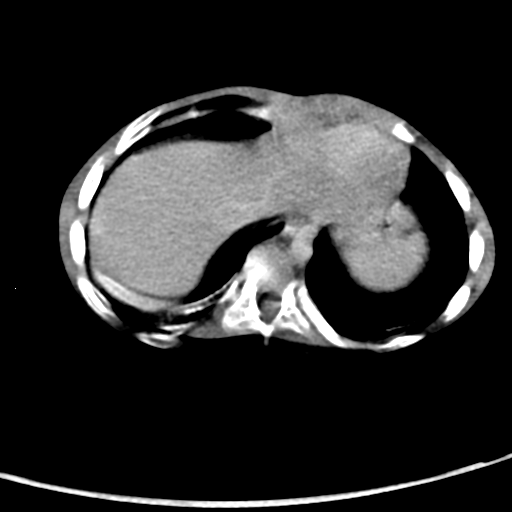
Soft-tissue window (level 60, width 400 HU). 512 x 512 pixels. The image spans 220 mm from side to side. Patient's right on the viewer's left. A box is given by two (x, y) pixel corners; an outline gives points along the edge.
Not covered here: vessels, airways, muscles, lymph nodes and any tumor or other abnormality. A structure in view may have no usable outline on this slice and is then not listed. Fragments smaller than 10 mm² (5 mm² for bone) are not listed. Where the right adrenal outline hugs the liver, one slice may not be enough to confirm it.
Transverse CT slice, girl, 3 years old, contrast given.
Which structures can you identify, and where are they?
[{"structure": "vertebral canal", "location": ["(261, 283)-(279, 299)"]},
{"structure": "right lung", "location": ["outline (249, 232) (252, 233) (248, 241) (249, 246) (241, 264) (234, 272) (216, 289) (203, 296) (196, 298) (192, 297) (213, 268) (214, 261) (222, 247) (235, 236)", "outline (220, 113) (234, 114) (236, 116) (250, 120) (253, 124) (253, 127) (249, 130) (247, 129) (237, 133) (233, 131) (213, 131) (195, 125) (196, 123) (200, 122) (208, 116)"], "area": "area 4.2 cm²"},
{"structure": "left lung", "location": ["outline (413, 150) (419, 151) (442, 176) (461, 210) (467, 238) (465, 275) (443, 308) (420, 327) (417, 321) (412, 320) (386, 327) (381, 337) (344, 334) (325, 317) (308, 288) (306, 270) (314, 254) (316, 240) (322, 233) (325, 235) (346, 276) (363, 292) (389, 296) (412, 286) (430, 268) (436, 249) (435, 236) (424, 220) (422, 207) (407, 194)"], "area": "area 20.8 cm²"},
{"structure": "heart", "location": ["outline (331, 120) (371, 124) (390, 133) (404, 145) (408, 154) (407, 170) (400, 187) (388, 201) (364, 211) (340, 209) (315, 196) (290, 171) (280, 150) (281, 136) (306, 124)"], "area": "area 16.6 cm²"},
{"structure": "esophagus", "location": ["(288, 214)-(304, 227)"]},
{"structure": "liver", "location": ["outline (271, 136) (278, 139) (279, 153) (288, 171) (318, 200) (348, 213) (358, 214) (377, 208) (383, 211) (356, 227) (292, 210) (249, 220) (214, 248) (193, 286) (175, 296) (127, 287) (95, 268) (90, 256) (92, 214) (106, 184) (125, 162) (149, 150) (181, 142) (209, 142) (251, 149)"], "area": "area 42.6 cm²"},
{"structure": "spleen", "location": ["outline (415, 232) (422, 232) (425, 236) (425, 258) (418, 271) (398, 287) (373, 289) (366, 286) (353, 274) (342, 255) (344, 248) (381, 244) (405, 238)"], "area": "area 6.1 cm²"},
{"structure": "stomach", "location": ["outline (390, 212) (397, 212) (403, 216) (404, 225) (402, 231) (398, 236) (386, 241) (363, 245) (349, 245) (344, 241) (344, 238) (352, 231)"], "area": "area 2.4 cm²"},
{"structure": "bone", "location": ["outline (75, 220) (79, 220) (83, 228) (84, 254) (81, 265) (79, 265) (74, 260) (70, 247) (69, 233) (71, 225)", "outline (100, 157) (103, 157) (103, 169) (99, 183) (88, 204) (84, 208) (81, 208) (78, 205) (80, 189) (92, 166)", "(78, 276)-(110, 313)", "(98, 274)-(130, 301)", "outline (159, 110) (159, 113) (148, 123) (149, 131) (135, 140) (120, 153) (115, 152) (115, 149) (124, 131) (136, 119) (143, 115) (147, 118)", "outline (190, 322) (192, 324) (177, 336) (178, 342) (176, 345) (172, 347) (162, 348) (150, 345) (141, 340) (139, 337) (140, 334) (152, 332) (160, 335) (168, 334) (169, 332) (166, 331) (162, 326) (173, 326) (187, 324)", "outline (254, 254) (262, 257) (272, 269) (270, 278) (265, 281) (260, 280) (257, 284) (255, 304) (259, 311) (259, 319) (266, 325) (274, 322) (281, 308) (282, 293) (290, 283) (294, 282) (295, 306) (308, 323) (307, 329) (299, 324) (300, 332) (275, 323) (271, 332) (266, 335) (257, 329) (248, 327) (247, 321) (241, 321) (238, 327) (229, 327) (224, 324) (223, 319) (226, 311) (234, 303) (231, 297) (222, 301) (219, 298) (213, 307) (208, 306) (195, 311) (187, 309) (186, 311) (190, 313) (181, 313) (178, 310) (180, 305) (206, 300) (207, 297) (224, 289) (227, 292) (235, 280) (237, 280) (235, 296) (238, 297) (246, 281) (245, 264) (248, 257)", "outline (302, 286) (305, 288) (306, 295) (314, 307) (345, 345) (338, 345) (333, 343) (319, 331) (302, 307) (298, 295) (298, 291)", "(382, 336)-(420, 347)", "(392, 123)-(413, 141)", "(445, 285)-(469, 319)", "(446, 170)-(470, 211)", "(469, 230)-(484, 271)"]},
{"structure": "body surface (skin)", "location": ["outline (236, 84) (302, 93) (350, 94) (377, 104) (412, 125) (464, 179) (489, 222) (494, 243) (493, 265) (487, 283) (473, 304) (458, 318) (407, 348) (385, 355) (262, 352) (239, 347) (185, 354) (145, 343) (97, 316) (74, 290) (60, 255) (58, 220) (68, 185) (104, 141) (139, 115) (182, 96)"]}]